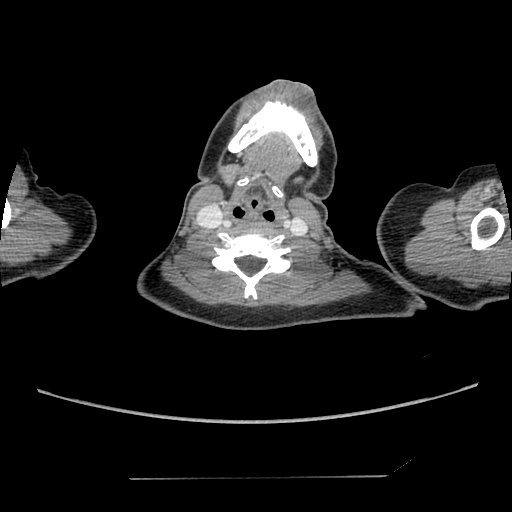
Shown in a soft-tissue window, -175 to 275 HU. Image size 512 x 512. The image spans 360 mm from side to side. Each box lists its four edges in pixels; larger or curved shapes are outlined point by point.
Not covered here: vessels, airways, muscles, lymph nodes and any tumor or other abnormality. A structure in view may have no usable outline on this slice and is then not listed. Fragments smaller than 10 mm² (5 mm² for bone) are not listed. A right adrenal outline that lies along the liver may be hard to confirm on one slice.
Transverse CT slice, boy, 15 years old, IV and oral contrast given.
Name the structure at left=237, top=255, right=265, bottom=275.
Vertebral canal.
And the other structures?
Bone: left=2, top=202, right=11, bottom=227; outline (254, 233) (261, 234) (263, 238) (267, 239) (282, 234) (284, 236) (282, 240) (274, 245) (279, 248) (288, 247) (290, 249) (279, 257) (282, 260) (290, 261) (289, 267) (281, 273) (269, 272) (263, 275) (254, 286) (257, 295) (255, 299) (251, 294) (247, 297) (244, 296) (245, 282) (235, 272) (231, 270) (219, 270) (212, 263) (212, 260) (218, 255) (214, 248) (227, 248) (223, 239) (225, 236) (220, 236) (220, 234) (227, 234) (233, 239) with a hole (248, 254) (264, 257) (267, 260) (265, 266) (251, 277) (243, 273) (234, 262) (236, 257); outline (268, 101) (272, 103) (277, 101) (281, 105) (284, 104) (303, 117) (316, 147) (317, 161) (313, 166) (308, 165) (303, 160) (289, 136) (281, 129) (265, 133) (239, 152) (229, 150) (228, 145) (240, 128); left=470, top=207, right=504, bottom=250
Body surface (skin): outline (23, 160) (31, 165) (45, 186) (85, 199) (95, 214) (96, 227) (84, 251) (60, 270) (44, 277) (4, 281) (0, 272) (1, 211) (16, 168); outline (276, 80) (290, 80) (308, 87) (331, 131) (336, 165) (326, 202) (327, 221) (343, 248) (357, 257) (375, 259) (379, 254) (378, 220) (398, 191) (416, 183) (445, 186) (468, 168) (489, 166) (497, 174) (510, 215) (510, 291) (503, 298) (472, 310) (431, 301) (402, 317) (338, 319) (273, 329) (217, 327) (174, 314) (146, 299) (138, 289) (138, 278) (176, 231) (213, 128) (235, 101)